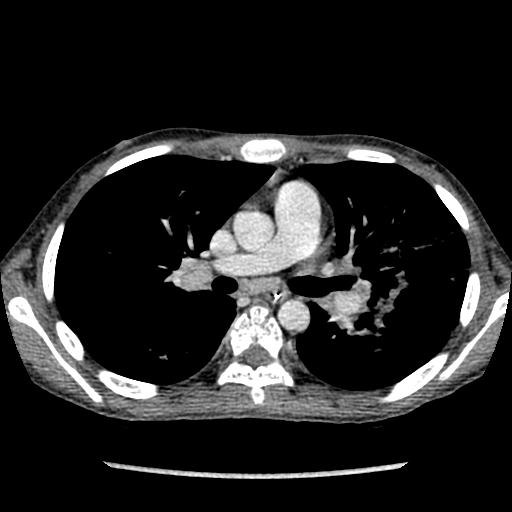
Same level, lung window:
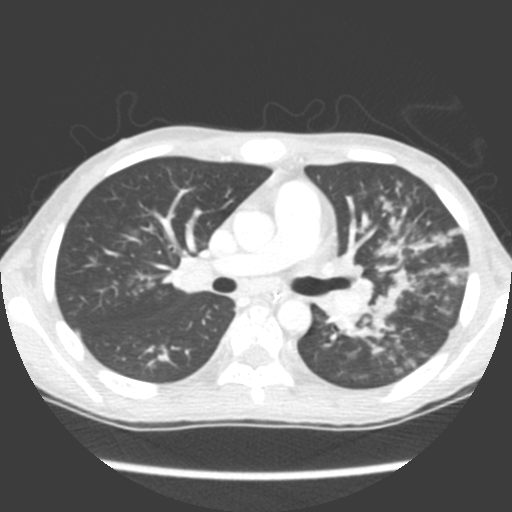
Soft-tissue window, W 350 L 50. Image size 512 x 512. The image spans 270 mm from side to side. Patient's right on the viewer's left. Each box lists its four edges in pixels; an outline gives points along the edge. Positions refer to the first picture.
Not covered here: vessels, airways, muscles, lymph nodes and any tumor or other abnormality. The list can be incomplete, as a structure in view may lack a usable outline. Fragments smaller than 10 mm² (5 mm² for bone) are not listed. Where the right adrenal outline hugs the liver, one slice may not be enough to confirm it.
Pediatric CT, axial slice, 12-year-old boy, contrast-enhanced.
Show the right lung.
Outline (159, 156) (242, 162) (271, 169) (270, 175) (212, 233) (205, 249) (195, 252) (192, 218) (185, 225) (185, 242) (190, 253) (183, 249) (179, 264) (173, 269) (162, 263) (155, 265) (170, 270) (162, 279) (165, 284) (170, 282) (188, 293) (214, 292) (212, 283) (221, 276) (230, 278) (236, 285) (224, 294) (235, 303) (235, 314) (213, 354) (196, 371) (170, 383) (127, 377) (103, 365) (64, 320) (54, 287) (56, 261) (64, 230) (82, 199) (111, 174) with a hole (170, 210) (174, 243) (157, 217) (166, 217).
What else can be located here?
Vertebral canal: left=245, top=347, right=267, bottom=365
Left lung: left=290, top=276, right=352, bottom=295; outline (341, 162) (394, 164) (420, 178) (457, 223) (458, 227) (449, 234) (462, 234) (469, 253) (468, 265) (456, 270) (466, 274) (465, 290) (457, 322) (445, 342) (436, 353) (404, 377) (371, 389) (348, 389) (325, 381) (306, 366) (296, 347) (312, 321) (312, 303) (328, 316) (325, 321) (332, 322) (341, 332) (360, 338) (380, 338) (383, 331) (394, 328) (384, 320) (396, 308) (398, 297) (404, 290) (413, 289) (402, 267) (393, 274) (395, 282) (386, 295) (379, 295) (372, 305) (369, 303) (373, 284) (361, 275) (362, 267) (354, 263) (354, 255) (359, 245) (374, 231) (372, 229) (356, 242) (357, 228) (353, 219) (349, 225) (347, 250) (342, 255) (336, 254) (338, 242) (334, 210) (324, 194) (304, 174) (304, 168) (309, 164) with a hole (363, 213) (368, 217) (369, 223) (361, 231) (361, 215) with a hole (435, 235) (443, 236) (445, 243) (436, 243) (417, 252) (409, 247) (422, 240) (431, 243) with a hole (402, 237) (403, 258) (400, 262) (395, 254) (386, 256) (378, 253) (385, 241) (394, 245) with a hole (378, 265) (395, 265) (396, 267) (380, 272) (377, 269); left=356, top=314, right=371, bottom=327
Thymus: outline (279, 168) (282, 168) (289, 173) (285, 174) (279, 172) (268, 183) (264, 185)
Esophagus: left=266, top=285, right=286, bottom=304
Bone: outline (15, 297) (22, 297) (27, 301) (34, 317) (48, 337) (55, 350) (63, 360) (73, 368) (85, 382) (100, 396) (99, 401) (95, 401) (60, 364) (49, 346) (35, 329) (26, 323) (17, 320) (10, 313) (8, 305) (10, 301); outline (60, 226) (62, 226) (62, 232) (55, 256) (53, 287) (51, 297) (48, 298) (44, 292) (42, 282) (43, 262) (48, 246) (56, 230); outline (59, 322) (63, 323) (78, 339) (83, 351) (80, 359) (75, 358) (69, 353) (61, 342) (56, 329) (56, 325); outline (103, 371) (110, 372) (139, 382) (151, 384) (154, 386) (155, 394) (146, 398) (135, 398) (117, 393) (109, 388) (100, 379) (100, 373); outline (156, 146) (166, 146) (169, 149) (163, 153) (140, 159) (110, 173) (107, 172) (116, 162) (121, 159) (136, 152); outline (275, 362) (280, 365) (288, 374) (292, 380) (292, 383) (291, 385) (287, 385) (282, 380) (277, 383) (261, 386) (260, 389) (263, 392) (263, 399) (260, 403) (256, 403) (254, 401) (251, 386) (234, 381) (226, 381) (223, 383) (219, 383) (218, 381) (220, 376) (233, 363) (241, 366) (249, 366) (255, 370) (260, 366) (267, 367); left=229, top=306, right=281, bottom=357; left=241, top=139, right=284, bottom=161; left=348, top=150, right=393, bottom=162; outline (441, 355) (446, 356) (444, 363) (438, 372) (421, 387) (402, 398) (394, 400) (385, 399) (392, 392) (398, 383) (434, 358); outline (437, 185) (450, 193) (462, 207) (468, 222) (467, 228) (464, 228) (459, 223) (443, 202) (436, 190); outline (506, 293) (506, 302) (502, 304) (502, 306) (505, 307) (504, 312) (487, 327) (458, 366) (447, 377) (440, 378) (440, 375) (458, 358) (464, 348) (485, 326) (496, 300); left=461, top=274, right=480, bottom=325
Body surface (skin): outline (174, 127) (247, 133) (376, 136) (417, 150) (444, 166) (469, 193) (511, 258) (510, 302) (482, 372) (456, 392) (409, 413) (357, 424) (261, 419) (131, 422) (93, 413) (44, 390) (24, 364) (1, 301) (1, 255) (59, 187) (87, 161) (134, 136)